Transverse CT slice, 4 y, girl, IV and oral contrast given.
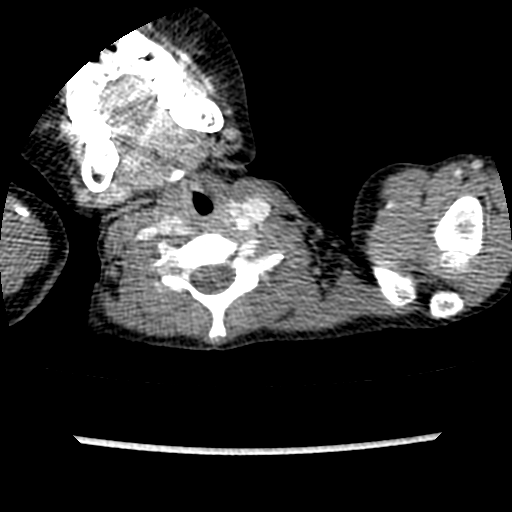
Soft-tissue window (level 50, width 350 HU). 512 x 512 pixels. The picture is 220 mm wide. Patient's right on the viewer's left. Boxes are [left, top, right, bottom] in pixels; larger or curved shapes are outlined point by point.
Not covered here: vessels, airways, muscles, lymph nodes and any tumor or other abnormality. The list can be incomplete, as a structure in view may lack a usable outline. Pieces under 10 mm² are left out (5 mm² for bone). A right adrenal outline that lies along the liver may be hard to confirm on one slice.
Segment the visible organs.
| Structure | Location |
|---|---|
| Vertebral canal | outline 209,263 223,264 231,269 233,273 233,279 231,284 226,289 217,292 209,292 196,287 192,283 192,271 200,265 |
| Esophagus | [207, 213, 228, 232] |
| Bone | outline 134,31 162,47 173,58 180,73 183,97 213,102 221,113 223,124 213,132 183,126 174,118 170,107 160,104 153,81 140,73 123,73 108,80 98,92 93,110 109,127 108,140 117,150 119,159 109,185 100,192 93,192 81,174 88,145 75,130 68,114 67,84 88,63 101,64 103,53 115,53 119,41; outline 204,234 219,234 235,243 235,248 223,262 199,265 195,268 190,268 189,271 185,268 176,269 168,262 155,265 162,257 160,249 163,246 170,245 179,249 196,237; outline 234,261 240,265 249,265 261,273 258,274 257,284 253,288 239,295 224,309 222,323 225,334 211,337 209,333 213,324 213,315 209,308 196,299 188,289 181,288 178,290 166,285 162,281 162,277 165,275 181,277 185,273 187,274 186,280 200,293 206,295 218,294 226,290 235,280 236,269 232,265; [170, 170, 183, 180]; outline 379,267 395,272 402,278 407,278 410,281 410,285 413,289 412,291 414,296 410,299 410,301 404,305 397,305 392,303 384,295 375,274 375,268; outline 441,293 455,294 462,302 461,307 455,312 444,316 434,315 432,313 431,308 432,299 434,296; outline 464,196 475,198 481,207 481,247 462,265 443,265 449,264 451,258 447,255 446,258 442,259 442,255 447,251 442,250 437,244 434,236 435,229 450,206 |
| Body surface (skin) | outline 188,10 200,11 211,17 235,53 247,95 257,170 330,225 346,223 360,188 381,168 398,163 432,162 465,153 486,158 493,166 510,206 507,210 511,231 510,292 479,313 435,328 385,330 336,339 268,342 209,351 143,345 108,337 90,324 88,306 98,267 96,239 87,222 74,218 68,224 65,264 46,298 25,315 9,312 1,303 0,229 4,211 1,207 13,192 35,188 39,184 27,156 28,142 36,125 63,87 85,65 131,32 |